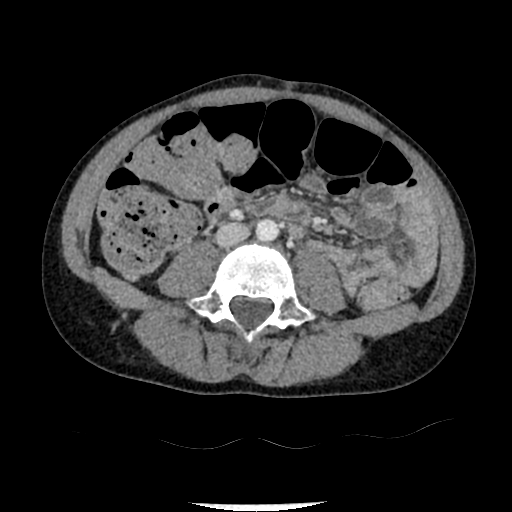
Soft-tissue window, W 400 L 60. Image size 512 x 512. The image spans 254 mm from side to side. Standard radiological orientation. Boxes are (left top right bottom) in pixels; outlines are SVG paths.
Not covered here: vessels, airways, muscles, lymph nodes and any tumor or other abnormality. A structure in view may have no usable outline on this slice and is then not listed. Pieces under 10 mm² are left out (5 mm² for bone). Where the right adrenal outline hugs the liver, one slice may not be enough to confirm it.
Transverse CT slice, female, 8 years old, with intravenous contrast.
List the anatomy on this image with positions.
Small intestine: outline M386 139L391 140L415 168L437 218L439 251L435 272L431 280L419 288H412L390 275H379L362 282L352 299L345 292L334 263L327 256L304 249L294 242L289 236L287 223L279 217L253 216L239 207L229 211L215 224L209 223L204 216L203 201L226 185L230 178L243 175L255 159L262 156L287 183L258 193L251 199L257 201L284 192L291 193L310 209V234L313 238L352 249L365 238L336 221L330 209L338 202L354 204L355 200L349 196H327L308 191L298 187L297 183L311 170L332 179L360 176L372 165Z. Large intestine: outline M282 97L297 98L307 103L318 121L325 116L340 118L381 137V146L368 168L355 175L330 176L316 166L310 149L303 173L290 182L258 146L255 158L241 174L231 175L207 196L192 202L201 212L203 227L191 240L171 253L153 272L134 282L123 279L102 253V230L95 213L100 190L114 167L132 147L157 132L173 114L203 106L268 102Z; (355 277 410 312). The bones are at outline M251 244L274 249L284 258L291 272L295 297L312 316L309 321H302L298 325L290 323L284 328L267 324L256 331L274 310V303L268 297L234 295L228 303L234 321L223 318L213 322L189 307V301L208 293L223 259L236 248Z with a hole M214 290L219 294L222 304L220 310L211 314L202 308L201 301L208 298Z with a hole M289 296L294 298L299 310L294 319L281 320L278 317L279 306L283 299Z. Skin surface at outline M237 74H260L289 81L319 83L359 98L418 144L452 184L473 236V292L467 315L451 348L421 378L396 389L367 394L302 398L197 394L108 372L80 356L56 329L44 299L41 259L52 207L72 169L93 144L130 116L206 82Z.